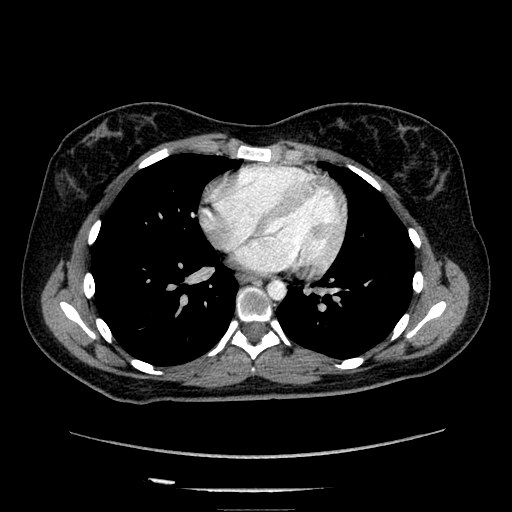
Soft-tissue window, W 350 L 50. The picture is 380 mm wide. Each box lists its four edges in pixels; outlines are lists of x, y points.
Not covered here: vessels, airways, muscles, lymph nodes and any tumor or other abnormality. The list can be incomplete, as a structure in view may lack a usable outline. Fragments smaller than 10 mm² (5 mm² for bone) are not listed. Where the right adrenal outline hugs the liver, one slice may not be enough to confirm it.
Pediatric CT, axial slice, girl aged 15, IV and oral contrast given.
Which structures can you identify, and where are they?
Spinal canal at outline (251, 321) (259, 321) (264, 325) (264, 333) (259, 340) (251, 340) (243, 332) (245, 324). Right lung at outline (177, 154) (222, 156) (239, 163) (212, 177) (201, 190) (197, 209) (189, 212) (189, 216) (197, 220) (219, 261) (233, 272) (237, 290) (227, 328) (211, 347) (182, 363) (155, 365) (129, 353) (100, 314) (92, 274) (92, 251) (106, 213) (128, 181) (143, 168) with a hole (202, 265) (216, 268) (209, 280) (191, 286) (181, 284) (172, 292) (165, 290) (168, 283) (178, 283) with a hole (184, 292) (188, 295) (188, 304) (175, 318) (173, 314); 117.5 cm². The left lung is at outline (325, 164) (346, 168) (372, 186) (404, 226) (413, 248) (411, 297) (407, 308) (379, 342) (353, 357) (333, 357) (297, 343) (286, 334) (276, 314) (291, 286) (300, 288) (305, 296) (317, 296) (315, 306) (319, 312) (328, 307) (323, 301) (325, 296) (342, 308) (339, 293) (350, 290) (319, 283) (342, 247) (350, 215) (346, 192); 74.5 cm². The heart is at outline (254, 162) (315, 170) (333, 179) (341, 188) (347, 209) (344, 236) (331, 263) (318, 279) (299, 283) (233, 267) (220, 257) (202, 231) (198, 207) (206, 185) (238, 166); 78.5 cm². Esophagus: left=255, top=277, right=268, bottom=288. Right breast: outline (148, 102) (178, 106) (211, 118) (223, 127) (167, 139) (144, 151) (104, 188) (73, 237) (59, 239) (38, 233) (34, 217) (40, 192) (62, 140) (99, 114) (121, 106); 58.5 cm². The left breast is at outline (337, 104) (372, 104) (401, 110) (442, 131) (453, 142) (461, 159) (475, 236) (457, 244) (436, 242) (399, 194) (377, 173) (343, 155) (290, 138) (288, 125) (296, 116) (313, 108); 71.5 cm². Bones at outline (61, 302) (69, 304) (77, 312) (85, 326) (94, 334) (95, 336) (93, 338) (77, 322) (70, 319) (65, 314) (60, 305); outline (87, 274) (91, 275) (94, 284) (94, 291) (89, 297) (84, 293) (83, 290) (84, 278); left=88, top=221, right=100, bottom=243; outline (98, 319) (102, 320) (108, 327) (110, 332) (110, 341) (106, 340) (100, 333) (96, 324) (96, 321); outline (134, 360) (139, 360) (149, 364) (154, 371) (158, 371) (161, 373) (153, 374) (142, 371) (132, 364); outline (164, 149) (167, 151) (167, 155) (148, 165) (143, 167) (140, 166) (140, 164) (146, 158); outline (234, 321) (237, 323) (237, 325) (223, 347) (213, 355) (210, 355) (210, 352) (218, 346) (230, 327) (231, 323); outline (238, 331) (245, 337) (246, 343) (251, 346) (259, 345) (262, 342) (262, 338) (270, 332) (272, 332) (278, 338) (279, 341) (276, 344) (266, 347) (259, 352) (254, 358) (252, 358) (242, 347) (232, 343) (233, 337); outline (241, 146) (245, 146) (248, 148) (268, 149) (270, 151) (270, 158) (268, 161) (263, 161) (257, 159) (249, 159) (245, 157) (238, 157) (238, 150); left=241, top=309, right=270, bottom=321; outline (273, 321) (276, 321) (279, 325) (283, 335) (289, 342) (288, 344) (284, 342) (280, 335) (272, 326) (271, 323); outline (352, 358) (360, 358) (362, 361) (359, 365) (354, 368) (346, 369) (337, 366) (341, 365) (345, 360); outline (349, 166) (353, 166) (373, 178) (379, 185) (379, 189) (352, 170); outline (404, 315) (408, 316) (408, 322) (401, 333) (393, 339) (392, 336) (394, 334) (394, 328); outline (442, 301) (445, 303) (443, 311) (437, 317) (431, 318) (426, 321) (412, 336) (408, 337) (408, 333) (414, 329) (427, 315) (432, 306); left=409, top=229, right=420, bottom=246; left=412, top=272, right=423, bottom=291. Skin surface at outline (140, 102) (172, 104) (216, 120) (238, 124) (270, 124) (325, 104) (363, 102) (397, 108) (436, 126) (452, 141) (461, 159) (471, 214) (489, 263) (487, 310) (475, 335) (454, 358) (431, 373) (363, 391) (320, 397) (127, 403) (99, 393) (64, 371) (36, 344) (22, 311) (22, 266) (42, 183) (54, 152) (72, 130) (98, 114).